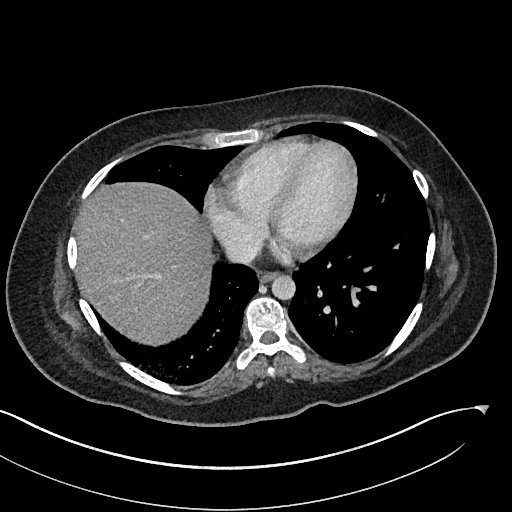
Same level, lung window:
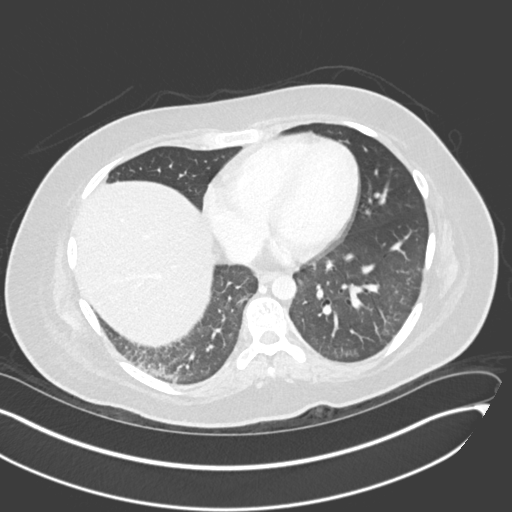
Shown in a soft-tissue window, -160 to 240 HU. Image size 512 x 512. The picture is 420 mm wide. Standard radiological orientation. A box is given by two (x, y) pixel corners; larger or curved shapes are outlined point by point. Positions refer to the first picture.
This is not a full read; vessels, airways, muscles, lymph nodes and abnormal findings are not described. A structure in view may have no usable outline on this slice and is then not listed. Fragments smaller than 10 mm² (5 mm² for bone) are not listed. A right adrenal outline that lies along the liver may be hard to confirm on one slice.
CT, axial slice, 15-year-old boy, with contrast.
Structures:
The spinal canal is at outline (266, 331) (273, 331) (277, 335) (277, 339) (271, 344) (263, 343) (260, 339) (261, 335). Right lung at outline (218, 262) (243, 264) (251, 268) (258, 279) (258, 288) (243, 311) (238, 342) (216, 373) (198, 383) (178, 385) (154, 377) (116, 351) (100, 326) (100, 318) (139, 344) (167, 344) (184, 335) (202, 314) (210, 294) (212, 268); outline (160, 145) (202, 150) (239, 146) (241, 150) (208, 186) (201, 210) (195, 208) (175, 190) (158, 183) (106, 181) (113, 167). Left lung at outline (313, 122) (354, 128) (388, 148) (411, 173) (425, 203) (429, 223) (423, 278) (417, 300) (391, 340) (380, 351) (360, 361) (347, 363) (324, 357) (303, 338) (288, 314) (296, 294) (293, 274) (340, 237) (352, 216) (358, 194) (358, 166) (346, 146) (311, 131) (283, 133) (294, 126) with a hole (384, 191) (386, 198) (381, 204) (380, 196) with a hole (399, 241) (400, 248) (393, 250) (391, 247) with a hole (328, 260) (332, 266) (327, 270) (325, 264) with a hole (365, 265) (373, 266) (366, 274) (361, 270) with a hole (352, 283) (362, 288) (357, 294) (362, 303) (358, 308) (349, 299) with a hole (369, 283) (376, 284) (378, 290) (370, 292) (363, 287) with a hole (318, 284) (324, 292) (319, 299) (315, 294) with a hole (328, 304) (332, 311) (326, 315) (321, 309) with a hole (334, 314) (338, 317) (338, 327) (335, 330) (333, 329). Heart at outline (299, 134) (310, 134) (337, 144) (352, 156) (356, 167) (356, 186) (345, 222) (319, 251) (301, 263) (282, 265) (265, 247) (247, 264) (229, 261) (203, 213) (211, 182) (235, 156) (252, 144). Esophagus: (260, 273)-(273, 283). Liver: outline (128, 181) (155, 184) (176, 192) (199, 214) (211, 236) (211, 271) (205, 307) (181, 336) (158, 345) (141, 343) (119, 332) (87, 301) (78, 285) (75, 227) (78, 214) (99, 187). Bones at outline (70, 238) (73, 238) (76, 243) (76, 262) (73, 267) (71, 267) (68, 262) (67, 253) (68, 242); outline (80, 300) (85, 301) (91, 309) (97, 321) (99, 333) (92, 327) (84, 315) (80, 307); outline (116, 160) (117, 161) (107, 171) (95, 187) (85, 197) (83, 197) (82, 195) (84, 190) (90, 180) (101, 169); outline (122, 362) (129, 364) (149, 376) (165, 383) (178, 393) (167, 393) (161, 391) (136, 379) (122, 367); outline (251, 129) (257, 131) (258, 138) (255, 141) (244, 142) (240, 144) (224, 145) (220, 147) (215, 144) (217, 139) (214, 137) (216, 134) (243, 132); outline (259, 298) (268, 298) (279, 304) (286, 323) (285, 338) (291, 345) (301, 350) (305, 358) (302, 362) (299, 362) (289, 353) (280, 349) (271, 355) (258, 352) (242, 369) (238, 368) (236, 363) (240, 355) (247, 348) (246, 344) (253, 342) (246, 313) (251, 302) with a hole (266, 329) (272, 329) (280, 339) (272, 344) (261, 343) (259, 337); outline (346, 122) (365, 126) (372, 130) (375, 133) (375, 135) (365, 133); outline (418, 304) (421, 305) (421, 310) (413, 327) (404, 340) (395, 349) (388, 353) (387, 352) (392, 345) (394, 339); outline (415, 170) (419, 172) (426, 181) (426, 196) (423, 195) (416, 183) (413, 173); outline (431, 234) (433, 234) (434, 236) (435, 245) (431, 263) (427, 267) (426, 254) (428, 248) (428, 240). Skin surface at outline (319, 84) (365, 90) (405, 108) (437, 137) (479, 195) (493, 228) (497, 266) (489, 306) (467, 346) (445, 363) (372, 397) (347, 405) (315, 405) (290, 417) (225, 427) (169, 423) (122, 407) (96, 403) (63, 389) (43, 375) (20, 346) (10, 324) (6, 276) (12, 248) (26, 212) (56, 163) (89, 135) (133, 114).